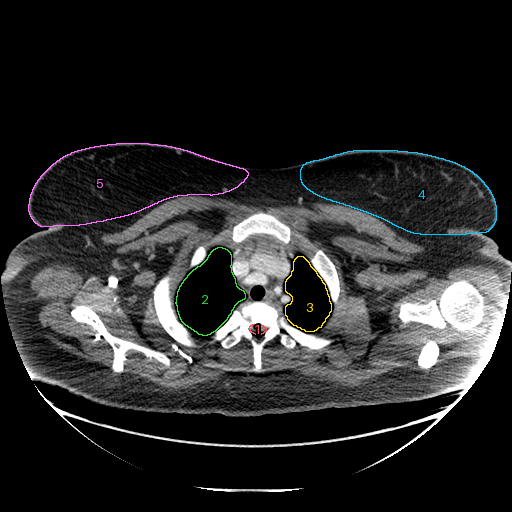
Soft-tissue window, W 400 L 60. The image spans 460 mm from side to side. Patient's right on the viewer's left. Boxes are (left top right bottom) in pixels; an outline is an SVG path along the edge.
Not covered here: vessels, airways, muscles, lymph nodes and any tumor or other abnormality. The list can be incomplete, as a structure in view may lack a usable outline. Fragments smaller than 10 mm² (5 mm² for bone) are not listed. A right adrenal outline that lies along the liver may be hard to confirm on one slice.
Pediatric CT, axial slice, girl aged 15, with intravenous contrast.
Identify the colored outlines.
1: spinal canal
2: right lung
3: left lung
4: left breast
5: right breast
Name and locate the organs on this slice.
The right breast is at outline M116 143L180 148L243 168L248 175L237 187L223 193L178 195L134 213L103 221L53 226H40L33 221L28 211L30 194L37 180L53 163L77 150Z. The right lung is at outline M217 247L225 248L230 252L231 271L236 285L244 291L245 298L234 306L227 319L215 331L202 335L181 321L175 303L176 296L179 286L187 275Z. The spinal canal is at (249 324 266 334). The left lung is at outline M297 256H303L316 271L325 284L331 303L329 315L321 327L314 331H305L293 325L285 315V306L292 300V297L285 291V281L291 274L293 261Z. Left breast at outline M353 150L417 152L464 166L490 190L496 205L494 224L488 231L479 233H413L365 211L321 197L302 184L300 169L306 162Z. The bones are at outline M81 305L91 307V309L98 316L106 328V330L112 336L163 354L168 359L169 363L167 365L153 356H148L140 350L130 348L124 353V368L121 371H116L113 368V347L104 336L94 329L91 325L85 322L77 321L72 316L71 312L77 306Z; outline M167 278L170 307L176 320L187 331L192 341L190 345L181 343L176 340L163 327L158 319L154 303V292L159 283Z; (192 247 204 265); outline M255 302L264 303L275 309L278 316L276 321L279 330V332L273 337L263 343L260 353L261 364L260 368L257 370L254 364V346L252 343L253 341L259 345L265 340L266 331L269 328L267 325L259 323L251 325L248 328L251 337L249 338L243 334L241 335L239 340L229 349L225 348L219 339H215L217 332L230 319L235 311L239 312L241 315L243 307Z; (232 214 290 242); outline M281 319L288 326L306 335L313 336L317 339L325 340L328 343L317 349L301 344L281 325Z; (282 336 295 351); outline M319 250L333 264L338 276L340 291L335 301L332 298L331 291L327 282L315 267L312 261Z; outline M463 280L477 290L483 298V304L487 306L484 314L471 327L468 333L458 330L445 319L446 326L438 328L420 321L409 320L405 322L399 316L400 307L404 303L423 305L431 300H435L439 310V299L443 292L453 283Z; (418 340 438 368). Skin surface: outline M125 142L175 146L247 168H283L357 150H395L436 156L470 170L482 180L494 198L496 220L490 235L502 254L511 260L510 294L488 363L473 385L435 423L426 426L421 420L436 405L429 400L317 408L257 417H229L218 413L167 415L107 407L36 382L27 371L11 330L2 296L1 270L12 250L35 229L29 212V199L40 177L71 151Z.